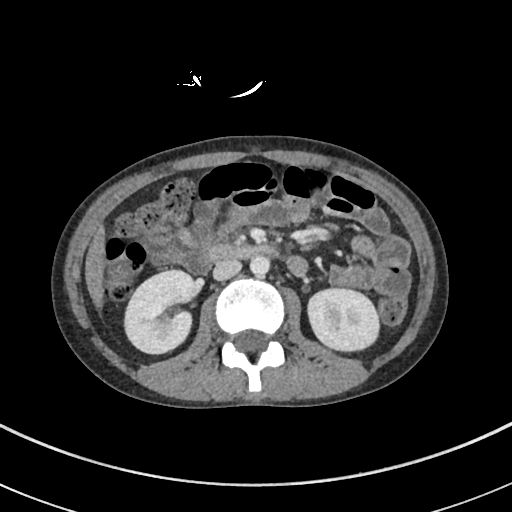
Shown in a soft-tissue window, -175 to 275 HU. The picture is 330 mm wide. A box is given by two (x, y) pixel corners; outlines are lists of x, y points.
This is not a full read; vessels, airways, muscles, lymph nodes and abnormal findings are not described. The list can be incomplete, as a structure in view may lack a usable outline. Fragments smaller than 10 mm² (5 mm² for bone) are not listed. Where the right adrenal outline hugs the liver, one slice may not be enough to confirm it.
Pediatric CT, axial slice, 5-year-old boy, contrast given.
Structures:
The liver is at (86, 226)-(103, 307). Duodenum: (210, 244)-(278, 260). The small bowel is at outline (237, 161) (265, 163) (274, 170) (273, 174) (278, 179) (290, 165) (315, 168) (328, 175) (346, 177) (373, 191) (377, 206) (389, 220) (391, 232) (411, 246) (408, 265) (411, 284) (407, 295) (390, 296) (373, 288) (364, 291) (331, 285) (328, 280) (331, 263) (340, 267) (355, 263) (374, 265) (371, 258) (352, 250) (350, 244) (355, 235) (368, 236) (376, 246) (384, 239) (354, 219) (330, 215) (315, 206) (307, 219) (286, 226) (248, 224) (237, 228) (225, 241) (209, 248) (212, 266) (204, 274) (196, 275) (178, 264) (152, 264) (149, 250) (140, 238) (162, 239) (177, 226) (190, 225) (198, 198) (198, 179) (220, 164); (284, 255)-(308, 277). Large bowel at outline (179, 176) (188, 177) (194, 183) (194, 197) (187, 220) (181, 225) (170, 224) (168, 234) (163, 237) (142, 233) (136, 237) (123, 238) (127, 243) (141, 243) (147, 251) (147, 261) (134, 278) (129, 297) (124, 301) (110, 299) (106, 288) (105, 243) (114, 232) (115, 219) (122, 213) (131, 213) (144, 204) (155, 202) (163, 186); (378, 297)-(407, 326). Right kidney: outline (167, 270) (183, 271) (195, 283) (194, 292) (188, 301) (173, 302) (164, 310) (169, 318) (186, 311) (191, 315) (191, 323) (187, 335) (178, 345) (161, 353) (146, 353) (127, 337) (124, 329) (125, 311) (133, 293) (143, 282). The left kidney is at outline (329, 288) (353, 290) (370, 301) (378, 319) (377, 335) (371, 344) (361, 349) (344, 351) (326, 345) (317, 337) (308, 316) (308, 302) (314, 294). Bone at outline (243, 279) (269, 284) (279, 294) (283, 304) (283, 317) (273, 333) (247, 328) (232, 334) (225, 331) (218, 323) (216, 305) (220, 294) (232, 282); outline (271, 341) (277, 342) (281, 346) (283, 350) (284, 360) (278, 366) (263, 367) (259, 371) (259, 380) (261, 383) (260, 390) (250, 391) (247, 373) (241, 368) (231, 368) (225, 365) (222, 360) (222, 348) (226, 342) (230, 342) (235, 349) (238, 352) (242, 353) (252, 365) (256, 365) (259, 361) (260, 356) (267, 349). Body surface (skin) at outline (259, 135) (309, 138) (351, 150) (392, 174) (422, 202) (439, 231) (447, 263) (447, 305) (435, 339) (408, 371) (388, 385) (323, 405) (238, 405) (197, 409) (152, 403) (116, 390) (78, 358) (56, 319) (51, 274) (56, 247) (66, 224) (95, 189) (139, 160) (201, 140).